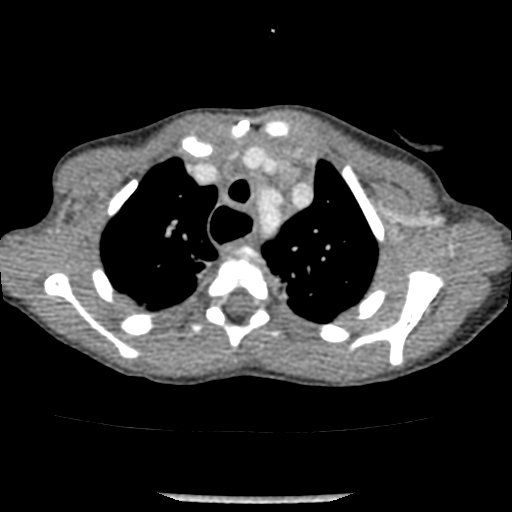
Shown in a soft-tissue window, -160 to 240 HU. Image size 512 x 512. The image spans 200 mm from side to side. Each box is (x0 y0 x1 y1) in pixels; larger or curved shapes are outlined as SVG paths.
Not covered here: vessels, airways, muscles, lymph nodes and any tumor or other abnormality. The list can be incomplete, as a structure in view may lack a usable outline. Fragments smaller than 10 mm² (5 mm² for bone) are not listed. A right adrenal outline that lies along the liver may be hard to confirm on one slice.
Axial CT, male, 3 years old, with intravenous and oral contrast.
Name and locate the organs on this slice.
[{"structure": "spinal canal", "location": ["(224 291 253 318)"]},
{"structure": "right lung", "location": ["outline M172 158L181 162L186 174L198 186H213L216 190L215 203L205 221V234L216 255L213 259H204L191 253L189 256L193 262L202 265L194 274L192 292L171 305L152 308L114 286L102 259L101 241L108 224L147 173Z with a hole M174 218L179 221L177 228L167 238L165 227Z"]},
{"structure": "left lung", "location": ["outline M319 162H326L339 175L377 248L375 265L360 297L326 321H316L297 312L289 286L298 275L294 270L288 274L275 273L263 252L266 244L273 245L278 241L289 220L314 202Z"]},
{"structure": "thymus", "location": ["(275 152 302 190)"]},
{"structure": "esophagus", "location": ["(208 202 257 249)"]},
{"structure": "skeleton", "location": ["outline M55 273H61L67 278L72 295L90 317L119 341L136 351V356H123L120 353L117 346L109 338L93 327L70 301L63 296L50 295L46 292L44 283L51 275Z", "(93 270 111 301)", "(108 180 137 214)", "(122 314 151 335)", "(182 137 211 156)", "(194 326 200 331)", "(206 307 224 325)", "(209 259 267 299)", "(225 310 268 345)", "(232 119 249 137)", "(266 122 287 135)", "(321 324 348 342)", "outline M347 166L351 170L357 183L381 222L384 230L383 238L381 240L375 235L372 230L358 200L342 174L344 168Z", "outline M415 271H425L433 274L441 280L442 284L405 337L402 346V360L398 364H393L390 361L391 345L386 339L374 340L352 348V344L359 338L389 328L400 319L409 288V275Z", "(359 290 384 319)"]},
{"structure": "outer skin contour", "location": ["outline M282 104L326 112L417 153L454 195L510 226L511 272L507 298L510 303L458 351L409 375L365 385L324 387L259 378L167 384L127 375L91 359L54 338L1 298L4 294L0 279L1 234L25 226L41 215L50 198L54 172L72 149L185 110Z"]}]